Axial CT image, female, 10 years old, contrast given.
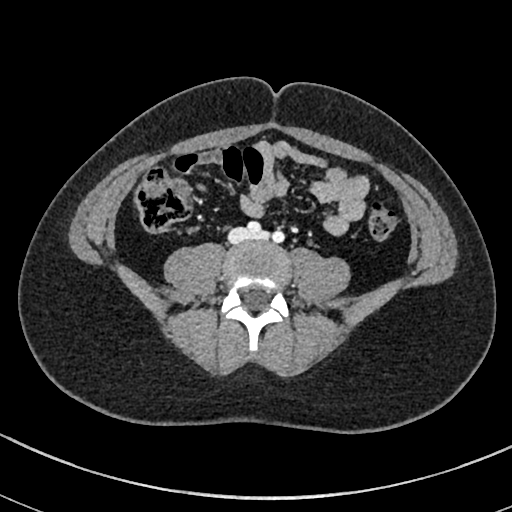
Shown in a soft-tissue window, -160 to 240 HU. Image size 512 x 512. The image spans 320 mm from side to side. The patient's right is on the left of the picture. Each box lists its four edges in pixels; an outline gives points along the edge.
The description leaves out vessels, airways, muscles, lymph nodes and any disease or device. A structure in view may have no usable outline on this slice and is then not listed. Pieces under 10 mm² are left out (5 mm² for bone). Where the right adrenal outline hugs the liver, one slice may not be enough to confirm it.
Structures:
Small intestine at outline (261, 140) (272, 144) (285, 140) (304, 153) (327, 159) (331, 167) (345, 168) (349, 178) (364, 174) (370, 188) (364, 198) (363, 217) (350, 222) (348, 230) (341, 236) (336, 237) (326, 231) (322, 226) (323, 219) (329, 214) (336, 215) (339, 203) (337, 200) (318, 203) (306, 189) (311, 181) (321, 180) (325, 170) (294, 161) (288, 156) (275, 158) (273, 165) (290, 186) (283, 197) (272, 198) (263, 204) (265, 213) (259, 218) (249, 217) (240, 209) (239, 196) (249, 190) (245, 176) (237, 184) (225, 177) (216, 163) (195, 165) (186, 175) (176, 173) (172, 168) (172, 159) (180, 154) (230, 144) (253, 144); about 29.5 cm² on this slice. Large intestine: outline (154, 166) (164, 168) (173, 178) (190, 185) (194, 191) (194, 203) (191, 215) (187, 219) (176, 222) (162, 231) (148, 232) (142, 227) (133, 203) (133, 195) (141, 178); left=368, top=202, right=399, bottom=241; about 15.5 cm² on this slice. Skeleton: outline (240, 278) (249, 278) (252, 280) (250, 283) (236, 289) (236, 293) (239, 297) (239, 305) (251, 317) (256, 318) (266, 312) (271, 307) (272, 300) (279, 294) (285, 301) (287, 307) (287, 314) (284, 315) (279, 321) (267, 323) (260, 329) (257, 336) (257, 347) (255, 349) (250, 348) (250, 338) (245, 324) (237, 319) (228, 317) (222, 309) (224, 299); left=256, top=279, right=273, bottom=287. Outer skin contour at outline (236, 76) (257, 78) (276, 87) (297, 82) (323, 84) (377, 107) (427, 150) (446, 172) (471, 211) (493, 271) (493, 336) (485, 356) (468, 381) (449, 401) (429, 415) (393, 429) (359, 434) (258, 423) (138, 424) (110, 417) (75, 400) (45, 374) (34, 358) (20, 323) (18, 285) (32, 236) (56, 194) (94, 153) (155, 104) (193, 86).